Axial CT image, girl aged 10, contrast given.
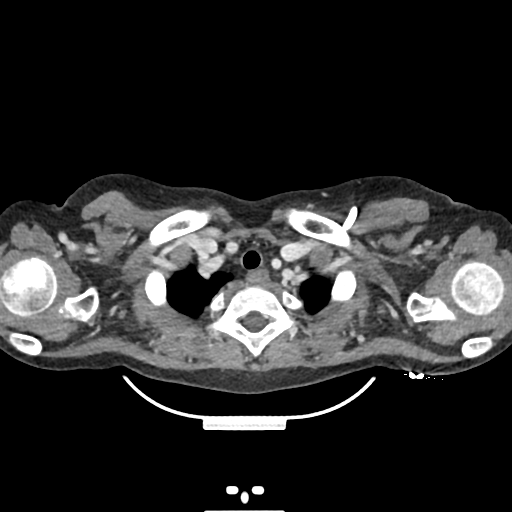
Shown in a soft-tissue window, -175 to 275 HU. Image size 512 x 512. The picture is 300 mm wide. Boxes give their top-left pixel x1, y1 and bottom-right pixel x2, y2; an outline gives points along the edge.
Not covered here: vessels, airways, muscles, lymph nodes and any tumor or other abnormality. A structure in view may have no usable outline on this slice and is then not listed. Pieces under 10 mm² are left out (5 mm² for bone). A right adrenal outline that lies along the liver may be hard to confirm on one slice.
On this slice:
[{"structure": "spinal canal", "location": ["x1=242 y1=312 x2=266 y2=332"]},
{"structure": "right lung", "location": ["outline [190, 265, 206, 280, 216, 272, 225, 272, 232, 276, 218, 289, 196, 317, 181, 313, 169, 303, 167, 298, 168, 280, 174, 273]"], "area": "6.9 cm²"},
{"structure": "left lung", "location": ["x1=300 y1=276 x2=329 y2=312"], "area": "2.7 cm²"},
{"structure": "esophagus", "location": ["x1=245 y1=269 x2=268 y2=282"]},
{"structure": "bones", "location": ["x1=2 y1=258 x2=56 y2=316", "x1=10 y1=333 x2=41 y2=354", "x1=64 y1=288 x2=98 y2=320", "x1=145 y1=271 x2=165 y2=305", "outline [185, 210, 206, 213, 206, 222, 198, 229, 189, 233, 172, 238, 157, 245, 152, 245, 150, 242, 150, 234, 152, 230, 166, 218]", "x1=211 y1=294 x2=223 y2=310", "outline [252, 287, 271, 293, 293, 322, 289, 328, 270, 340, 257, 355, 254, 355, 239, 340, 212, 327, 224, 314, 232, 298, 239, 292] with a hole [252, 309, 258, 310, 266, 316, 269, 315, 275, 320, 259, 332, 249, 332, 236, 319]", "x1=282 y1=292 x2=300 y2=308", "outline [293, 210, 300, 212, 311, 212, 332, 220, 345, 230, 349, 239, 349, 245, 337, 245, 301, 233, 289, 221, 288, 216]", "x1=332 y1=271 x2=355 y2=300", "x1=407 y1=293 x2=455 y2=321", "x1=451 y1=262 x2=503 y2=314", "x1=462 y1=337 x2=491 y2=357"]},
{"structure": "skin surface", "location": ["outline [107, 174, 130, 174, 177, 187, 212, 188, 241, 198, 264, 198, 291, 190, 322, 188, 366, 176, 399, 176, 459, 202, 496, 212, 509, 218, 511, 223, 510, 348, 484, 363, 447, 375, 422, 372, 415, 375, 397, 368, 369, 369, 266, 393, 204, 389, 150, 379, 124, 369, 43, 369, 1, 352, 1, 210, 22, 200, 51, 204, 61, 202, 83, 184]"]}]